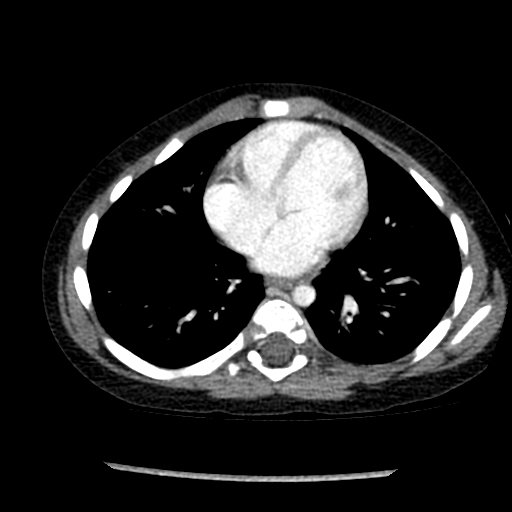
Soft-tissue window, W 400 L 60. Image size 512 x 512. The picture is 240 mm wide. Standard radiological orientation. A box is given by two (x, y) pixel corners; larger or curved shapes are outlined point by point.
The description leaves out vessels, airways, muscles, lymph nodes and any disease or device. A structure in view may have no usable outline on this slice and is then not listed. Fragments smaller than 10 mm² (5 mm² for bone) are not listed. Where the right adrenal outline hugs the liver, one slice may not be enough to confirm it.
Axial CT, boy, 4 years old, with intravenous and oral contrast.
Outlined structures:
- Spinal canal: (263, 336)-(292, 365)
- Right lung: outline (241, 120) (254, 120) (256, 123) (231, 142) (212, 165) (201, 191) (201, 212) (213, 240) (241, 259) (242, 275) (225, 279) (227, 286) (223, 295) (227, 297) (235, 293) (239, 300) (238, 287) (249, 277) (260, 278) (263, 295) (245, 324) (219, 349) (176, 365) (156, 363) (120, 342) (105, 327) (98, 314) (88, 275) (90, 250) (98, 225) (137, 180) (163, 164) (192, 139) (213, 128) with a hole (201, 169) (204, 175) (188, 198) (181, 187) (196, 180) with a hole (162, 202) (172, 205) (182, 214) (184, 221) (167, 212) (162, 217) (156, 212) (143, 213) (140, 209) (155, 207) with a hole (218, 302) (222, 302) (226, 309) (214, 322) (207, 309) (214, 308) with a hole (194, 306) (198, 306) (200, 311) (184, 326) (182, 336) (164, 342) (173, 332) (174, 327) (170, 324)
- Left lung: outline (358, 137) (408, 174) (447, 219) (455, 236) (460, 262) (455, 291) (436, 324) (408, 352) (377, 363) (347, 359) (329, 350) (318, 338) (306, 314) (317, 298) (316, 280) (356, 236) (369, 212) (368, 177) (355, 140) with a hole (345, 293) (355, 298) (360, 309) (360, 314) (346, 326) (341, 324) (338, 314)
- Heart: outline (279, 120) (307, 122) (341, 132) (356, 146) (367, 181) (367, 210) (360, 226) (342, 247) (330, 253) (319, 271) (305, 276) (281, 276) (252, 268) (217, 238) (204, 210) (207, 184) (224, 154) (253, 129)
- Esophagus: (263, 276)-(296, 291)
- Bones: (73, 267)-(90, 307); (82, 214)-(97, 249); outline (240, 334) (243, 337) (242, 346) (209, 373) (203, 375) (179, 375) (169, 379) (158, 379) (133, 369) (115, 356) (105, 343) (107, 339) (112, 340) (156, 368) (177, 372) (224, 349); (110, 176)-(131, 201); (155, 138)-(181, 163); (229, 364)-(238, 375); outline (251, 351) (255, 351) (261, 358) (261, 364) (264, 367) (270, 369) (289, 367) (297, 355) (304, 356) (306, 362) (300, 368) (274, 381) (260, 371) (248, 359) (248, 354); (254, 300)-(305, 343); (264, 101)-(288, 116); outline (410, 170) (413, 170) (418, 173) (433, 187) (439, 194) (442, 201) (442, 205) (438, 205) (427, 194) (414, 178); outline (446, 319) (450, 321) (450, 324) (444, 336) (426, 355) (415, 361) (414, 359) (416, 356) (416, 350) (419, 345) (440, 322); (450, 214)-(467, 253); outline (488, 305) (490, 306) (490, 308) (487, 314) (461, 340) (453, 344) (451, 342) (452, 340) (469, 319) (480, 308); outline (468, 266) (471, 268) (472, 271) (472, 282) (468, 296) (463, 306) (459, 312) (456, 315) (454, 315) (454, 302) (456, 291) (462, 273) (464, 269)
- Skin surface: outline (250, 82) (315, 84) (360, 98) (424, 134) (469, 178) (510, 240) (511, 249) (510, 302) (493, 349) (475, 376) (435, 398) (363, 415) (183, 414) (120, 400) (89, 381) (69, 361) (50, 329) (42, 296) (44, 253) (65, 203) (103, 157) (141, 128) (203, 94)